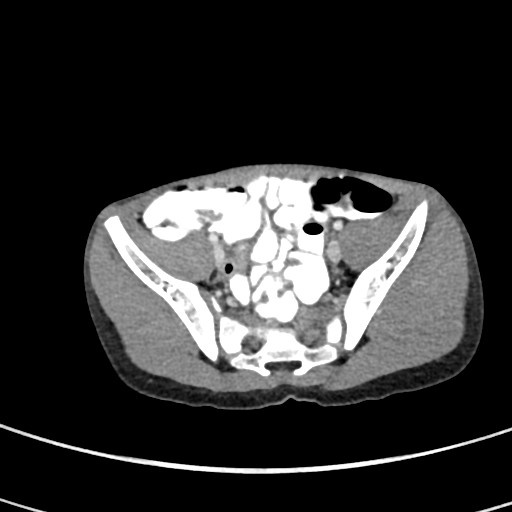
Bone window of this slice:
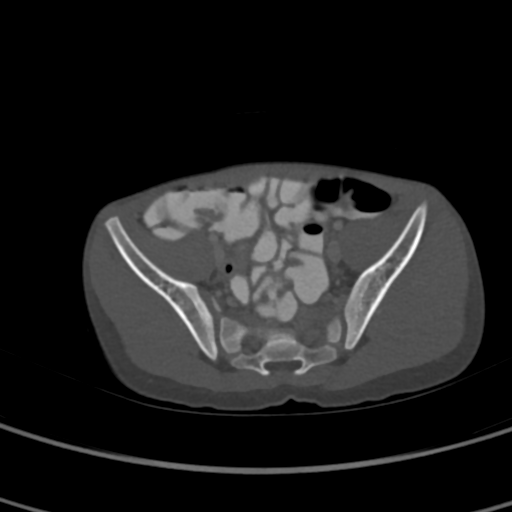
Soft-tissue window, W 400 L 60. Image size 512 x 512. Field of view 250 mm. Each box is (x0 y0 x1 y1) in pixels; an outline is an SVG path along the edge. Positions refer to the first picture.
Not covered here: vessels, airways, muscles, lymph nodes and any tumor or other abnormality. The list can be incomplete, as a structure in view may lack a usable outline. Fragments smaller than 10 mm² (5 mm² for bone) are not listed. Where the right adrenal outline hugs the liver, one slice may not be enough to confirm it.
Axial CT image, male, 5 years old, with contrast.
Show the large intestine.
At (142 184 203 241); outline M315 174L358 176L392 193L394 203L371 219L334 218L323 254L330 277L329 290L313 305L301 303L295 316L286 323L272 318L262 319L250 305L252 293L265 275L278 276L286 267L287 256L297 245L298 229L312 216L310 188Z.
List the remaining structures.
Small intestine: outline M266 172L295 178L309 177L310 216L297 228L295 245L285 257V266L277 274H264L244 306L232 295L221 275L227 253L224 240L217 233L208 231L204 223L187 210V197L200 185L246 183Z
Bones: outline M112 216L119 218L132 241L159 268L174 278L188 281L197 287L213 317L218 350L214 360L198 346L172 307L144 283L120 255L104 225Z; (211 298 220 311); (219 317 249 353); outline M262 327L285 332L291 331L295 339L310 350L318 349L328 344L335 349L336 356L330 361L311 367L301 375L294 374V371L302 365V362L298 359L267 361L263 365L269 371V374L266 376L252 369L233 365L231 360L239 354L241 353L246 356L254 355L262 348L266 342L263 338H259L256 333L257 329Z; (327 318 341 343); outline M424 201L427 205L425 224L413 255L389 287L356 344L351 349H346L344 343L347 325L344 307L356 280L367 267L386 252L414 210Z
Skin surface: outline M258 162H301L342 168L413 180L435 189L463 221L479 266L483 288V327L471 360L457 374L430 387L335 407L288 402L265 409L232 411L162 401L126 385L114 372L102 350L84 293V248L93 222L113 202L159 184Z